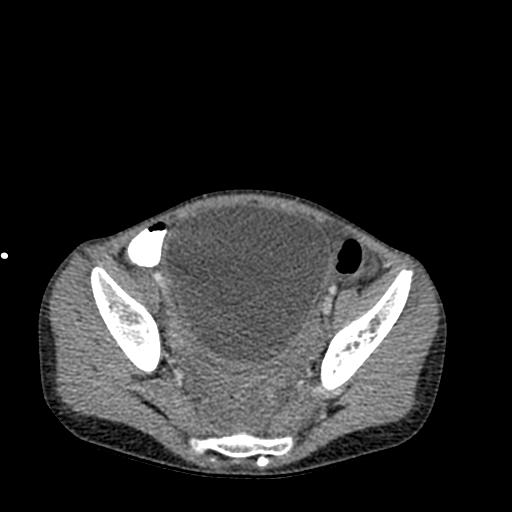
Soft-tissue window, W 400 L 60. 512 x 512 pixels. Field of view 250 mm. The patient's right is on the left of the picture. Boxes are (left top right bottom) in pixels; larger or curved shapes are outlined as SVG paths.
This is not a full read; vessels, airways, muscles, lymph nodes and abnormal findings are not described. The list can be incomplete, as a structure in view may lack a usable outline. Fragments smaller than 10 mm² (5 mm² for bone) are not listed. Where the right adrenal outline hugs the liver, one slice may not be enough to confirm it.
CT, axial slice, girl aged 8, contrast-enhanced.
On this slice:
Small intestine at outline M161 219H164L168 223V227L161 240L159 260L157 265L155 267L148 268H141L134 265L126 257L125 250L127 245L143 229Z. Urinary bladder: outline M242 203L274 206L315 220L327 236L332 257L317 306L292 348L286 354L268 360L232 364L202 351L191 338L170 285L163 247L172 227L189 214Z. Rectum: outline M239 371L285 374L294 379L295 392L262 429L217 431L207 427L187 398L183 380L189 375H227Z. Large intestine: outline M329 227L338 228L349 233L377 256L379 260V268L375 275L351 282H340L332 277L335 248L328 231Z. Skeleton: outline M96 267L102 268L146 310L155 322L160 355L156 366L151 371L139 368L110 333L99 312L92 290L91 274Z; outline M235 435H246L260 440H272L275 438L279 439L290 437L291 446L288 450L280 455L259 452L251 455L236 457L222 453L210 447L202 448L200 451H197L191 443L192 440L201 441L219 439Z; (258 458 266 465); outline M402 270L411 271V280L405 303L397 319L374 350L343 383L333 389L327 388L321 378V366L331 341L339 331L370 310Z. The outer skin contour is at outline M227 189L273 190L315 202L412 256L426 270L445 315V354L431 411L409 439L371 457L301 475L272 479L217 478L173 471L98 449L73 434L55 414L46 400L40 380L38 319L46 287L62 261L84 242L149 220L195 196Z.